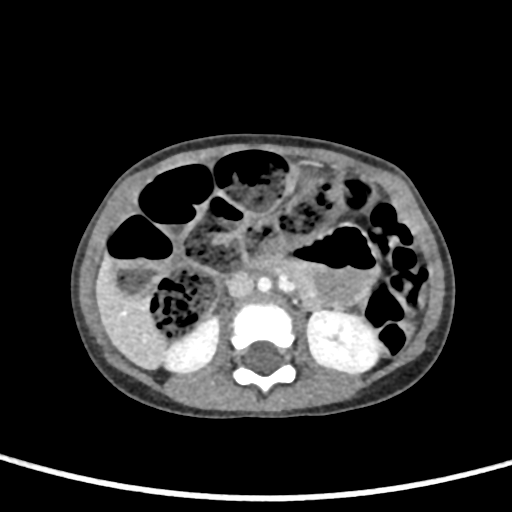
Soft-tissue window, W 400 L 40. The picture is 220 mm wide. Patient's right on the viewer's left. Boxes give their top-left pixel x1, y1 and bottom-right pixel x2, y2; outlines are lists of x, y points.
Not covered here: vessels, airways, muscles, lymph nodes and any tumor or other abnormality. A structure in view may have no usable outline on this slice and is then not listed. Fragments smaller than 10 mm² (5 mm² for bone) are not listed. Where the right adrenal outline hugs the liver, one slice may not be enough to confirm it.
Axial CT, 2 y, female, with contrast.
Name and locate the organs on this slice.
Vertebral canal: x1=245 y1=341 x2=281 y2=375
Liver: outline [107, 253, 115, 287, 126, 298, 143, 306, 163, 338, 165, 346, 163, 359, 154, 369, 142, 367, 126, 357, 110, 339, 104, 327, 95, 288, 102, 261]
Stomach: x1=339 y1=178 x2=377 y2=213
Pancreas: outline [290, 262, 301, 264, 309, 270, 312, 277, 315, 296, 320, 306, 318, 310, 310, 311, 304, 307, 298, 288, 287, 270, 287, 265]
Duodenum: outline [341, 223, 354, 224, 364, 233, 379, 262, 375, 279, 354, 305, 327, 307, 320, 304, 312, 272, 302, 263, 292, 260, 276, 267, 258, 266, 266, 256, 281, 254, 305, 244]
Large bowel: outline [247, 148, 268, 149, 297, 164, 336, 172, 343, 211, 322, 233, 283, 251, 266, 253, 248, 270, 226, 278, 213, 311, 188, 334, 167, 344, 146, 307, 117, 287, 105, 238, 141, 187, 156, 173]; outline [379, 198, 391, 200, 405, 218, 425, 255, 430, 276, 428, 298, 417, 328, 406, 347, 392, 357, 380, 353, 377, 338, 362, 316, 365, 300, 380, 273, 381, 261, 373, 242, 354, 219, 365, 214]
Right kidney: x1=165 y1=317 x2=219 y2=372
Left kidney: outline [321, 310, 351, 314, 370, 329, 378, 349, 378, 358, 373, 366, 360, 373, 348, 373, 328, 369, 315, 361, 308, 346, 307, 326, 311, 316]
Bone: x1=232 y1=304 x2=293 y2=349; outline [287, 365, 292, 367, 295, 372, 293, 379, 288, 382, 275, 382, 265, 390, 255, 383, 239, 383, 234, 377, 234, 373, 239, 368, 245, 368, 259, 376, 266, 377, 271, 375, 281, 367]
Body surface (skin): outline [242, 135, 303, 136, 350, 146, 390, 162, 417, 189, 447, 246, 454, 277, 454, 304, 447, 337, 437, 358, 416, 382, 402, 392, 373, 405, 326, 415, 209, 419, 171, 413, 129, 397, 115, 387, 90, 358, 72, 310, 71, 271, 82, 235, 107, 192, 131, 167, 165, 148, 198, 138]